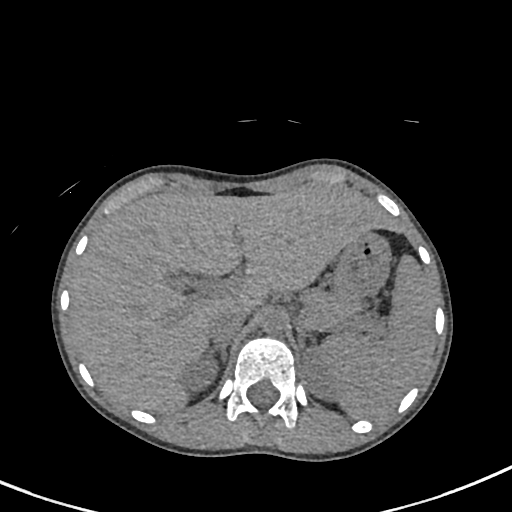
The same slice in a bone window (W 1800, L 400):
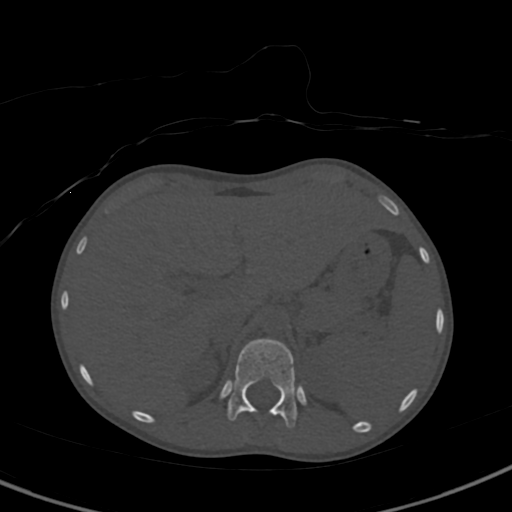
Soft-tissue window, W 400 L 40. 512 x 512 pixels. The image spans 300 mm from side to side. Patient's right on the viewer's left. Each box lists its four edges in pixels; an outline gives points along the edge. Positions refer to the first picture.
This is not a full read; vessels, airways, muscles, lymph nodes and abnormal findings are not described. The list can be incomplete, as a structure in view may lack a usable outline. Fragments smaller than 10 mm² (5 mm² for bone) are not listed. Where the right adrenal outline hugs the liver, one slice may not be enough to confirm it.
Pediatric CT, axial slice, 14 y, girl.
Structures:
Spinal canal: outline (260, 382) (270, 384) (275, 387) (278, 391) (278, 398) (276, 402) (267, 409) (261, 409) (256, 407) (252, 404) (247, 396) (247, 389) (249, 386)
Liver: outline (311, 182) (337, 183) (364, 194) (406, 228) (416, 248) (399, 231) (370, 229) (349, 240) (308, 286) (270, 291) (233, 338) (211, 337) (203, 352) (184, 368) (181, 380) (188, 402) (179, 411) (168, 414) (145, 412) (120, 401) (98, 385) (73, 344) (69, 319) (70, 292) (78, 259) (95, 228) (107, 216) (153, 194) (262, 197) with a hole (175, 269) (188, 270) (198, 276) (191, 293) (180, 294) (161, 284) (161, 277)
Gallbladder: outline (172, 272) (187, 272) (193, 275) (195, 278) (195, 282) (191, 290) (188, 292) (183, 292) (166, 286) (162, 281) (163, 278) (167, 274)
Spleen: outline (403, 253) (410, 254) (419, 263) (431, 291) (434, 321) (429, 353) (414, 383) (389, 412) (376, 419) (355, 418) (346, 413) (338, 401) (323, 348) (324, 339) (337, 333) (357, 333) (376, 338) (385, 335)
Stomach: outline (368, 233) (383, 237) (389, 245) (391, 263) (388, 275) (384, 282) (372, 293) (354, 299) (343, 299) (332, 287) (332, 277) (336, 264) (349, 244)
Pancreas: outline (313, 287) (327, 290) (345, 302) (371, 299) (383, 322) (383, 334) (370, 335) (359, 331) (311, 330) (305, 327) (300, 320) (300, 294) (304, 290)
Right adrenal gland: outline (213, 339) (221, 340) (227, 344) (225, 350) (225, 364) (221, 361) (219, 352) (217, 350) (214, 356) (205, 355) (210, 348)
Left adrenal gland: outline (295, 326) (314, 334) (318, 340) (318, 343) (313, 345) (310, 339) (307, 337) (302, 355) (297, 340) (297, 331)
Right kidney: outline (200, 357) (208, 357) (215, 360) (217, 364) (217, 372) (211, 383) (204, 389) (200, 391) (191, 391) (187, 387) (183, 379) (183, 374) (187, 367)
Left kidney: outline (310, 346) (317, 346) (323, 352) (333, 390) (333, 399) (323, 399) (316, 397) (311, 393) (306, 385) (303, 372) (303, 357) (306, 349)
Bones: left=60, top=291, right=68, bottom=309; left=76, top=236, right=87, bottom=254; left=79, top=364, right=93, bottom=385; left=132, top=410, right=154, bottom=423; outline (257, 339) (270, 339) (282, 343) (293, 358) (293, 384) (296, 389) (300, 385) (302, 387) (306, 402) (301, 403) (296, 395) (293, 395) (296, 416) (295, 423) (291, 426) (287, 426) (279, 414) (274, 415) (269, 412) (280, 398) (280, 391) (271, 379) (262, 376) (248, 386) (245, 396) (256, 411) (242, 411) (233, 420) (229, 419) (227, 414) (228, 401) (233, 391) (220, 397) (226, 381) (230, 380) (233, 383) (236, 379) (235, 369) (240, 352) (248, 343); left=352, top=421, right=371, bottom=432; left=379, top=196, right=399, bottom=215; left=399, top=389, right=417, bottom=411; left=419, top=247, right=429, bottom=263; left=435, top=308, right=444, bottom=333
Skin surface: outline (319, 158) (351, 163) (386, 185) (413, 214) (439, 256) (451, 301) (451, 343) (441, 376) (424, 405) (380, 443) (355, 455) (329, 461) (302, 461) (261, 453) (219, 457) (185, 455) (144, 441) (100, 414) (81, 395) (68, 375) (56, 343) (51, 309) (54, 279) (64, 248) (100, 195) (124, 176) (151, 166) (176, 164) (234, 174) (258, 174)